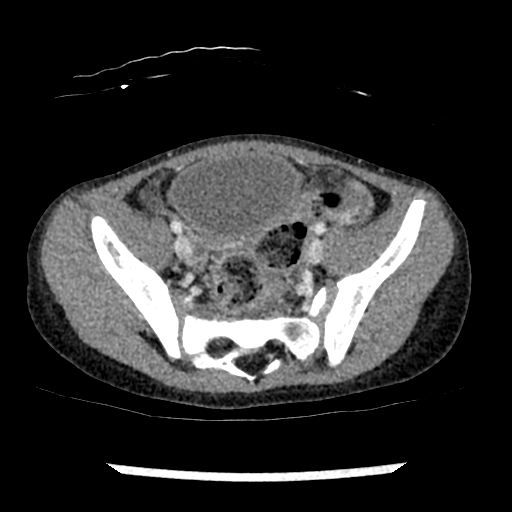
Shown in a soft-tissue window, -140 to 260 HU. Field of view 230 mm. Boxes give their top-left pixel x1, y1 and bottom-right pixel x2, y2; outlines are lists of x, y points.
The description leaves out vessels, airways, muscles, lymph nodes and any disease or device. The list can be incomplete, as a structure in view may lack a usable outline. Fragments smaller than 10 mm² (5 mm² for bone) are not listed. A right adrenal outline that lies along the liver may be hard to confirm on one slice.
Pediatric CT, axial slice, female, 5 years old, IV contrast given.
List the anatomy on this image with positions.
Urinary bladder: outline [245, 152, 273, 154, 295, 166, 301, 175, 299, 193, 284, 213, 256, 233, 234, 241, 210, 241, 198, 234, 177, 211, 170, 200, 170, 188, 194, 164]. Rectum at outline [233, 251, 242, 251, 252, 255, 259, 263, 265, 277, 265, 294, 261, 304, 240, 314, 228, 314, 222, 311, 217, 305, 212, 292, 213, 272, 216, 263, 224, 255]. The large intestine is at outline [309, 189, 336, 190, 342, 194, 344, 205, 336, 219, 314, 221, 309, 226, 307, 244, 300, 262, 295, 268, 283, 274, 285, 283, 283, 292, 269, 299, 266, 271, 250, 250, 249, 243, 255, 235, 283, 217, 300, 195]. Bones at outline [96, 216, 103, 218, 126, 248, 152, 269, 167, 286, 178, 319, 176, 338, 179, 357, 168, 354, 147, 320, 99, 258, 91, 229, 92, 219]; outline [186, 316, 218, 322, 267, 320, 279, 317, 306, 318, 317, 326, 319, 340, 313, 351, 303, 359, 277, 338, 270, 338, 262, 345, 245, 349, 227, 336, 214, 336, 205, 343, 202, 352, 215, 360, 236, 351, 238, 354, 231, 362, 239, 370, 253, 377, 249, 379, 221, 368, 197, 367, 194, 358, 199, 354, 189, 354, 182, 344]; x1=265 y1=360 x2=279 y2=373; x1=309 y1=288 x2=326 y2=316; outline [415, 199, 421, 199, 425, 203, 420, 227, 409, 253, 377, 287, 342, 359, 334, 365, 331, 364, 324, 346, 324, 324, 338, 292, 337, 283, 348, 275, 363, 271, 379, 258, 396, 236, 410, 204]. The skin surface is at outline [233, 134, 281, 135, 321, 144, 419, 179, 445, 199, 466, 236, 471, 281, 461, 329, 441, 359, 408, 380, 336, 399, 219, 411, 151, 399, 118, 389, 80, 370, 48, 344, 36, 328, 28, 307, 27, 254, 33, 231, 50, 204, 81, 182, 184, 144].